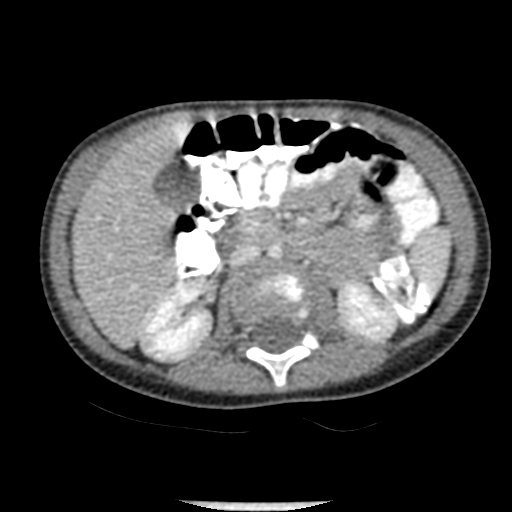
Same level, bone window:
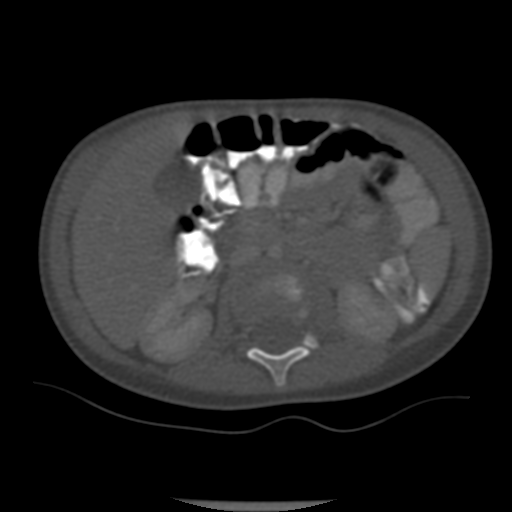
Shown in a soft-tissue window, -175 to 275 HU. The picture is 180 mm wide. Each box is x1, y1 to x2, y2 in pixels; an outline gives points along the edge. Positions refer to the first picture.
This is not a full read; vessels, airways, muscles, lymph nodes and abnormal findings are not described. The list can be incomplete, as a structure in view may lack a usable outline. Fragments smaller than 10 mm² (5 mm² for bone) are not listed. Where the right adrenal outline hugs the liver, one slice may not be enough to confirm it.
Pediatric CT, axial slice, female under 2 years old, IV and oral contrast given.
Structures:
Liver: outline [183, 120, 189, 124, 173, 155, 151, 181, 155, 199, 172, 215, 167, 234, 172, 277, 144, 303, 134, 340, 129, 346, 122, 347, 111, 340, 94, 320, 78, 287, 73, 254, 76, 217, 90, 184, 122, 146, 146, 133]
Right kidney: outline [194, 281, 214, 282, 216, 286, 214, 298, 208, 302, 200, 302, 212, 315, 211, 331, 207, 339, 196, 352, 176, 363, 161, 363, 148, 358, 143, 354, 138, 342, 138, 328, 146, 307, 164, 290]
Gallbladder: outline [176, 160, 184, 160, 195, 166, 200, 177, 200, 190, 197, 199, 191, 205, 180, 210, 171, 209, 165, 205, 158, 197, 154, 187, 154, 182, 161, 171, 169, 163]
Large intestine: outline [258, 112, 326, 118, 336, 122, 336, 126, 289, 164, 249, 159, 240, 165, 235, 171, 235, 182, 243, 211, 232, 216, 217, 237, 217, 270, 208, 277, 182, 279, 176, 271, 172, 223, 178, 213, 198, 200, 202, 190, 199, 167, 178, 154, 182, 140, 193, 124, 200, 120]; outline [393, 255, 399, 255, 403, 258, 417, 284, 430, 299, 426, 311, 409, 323, 403, 324, 399, 321, 396, 310, 380, 291, 374, 280, 374, 271, 378, 262]
Small intestine: outline [345, 127, 361, 128, 399, 147, 431, 188, 441, 209, 440, 222, 417, 232, 406, 246, 391, 244, 372, 221, 360, 193, 340, 183, 293, 193, 272, 209, 246, 208, 238, 182, 238, 172, 243, 166, 251, 162, 264, 166, 289, 166, 333, 132]
Left kidney: outline [346, 279, 355, 279, 362, 282, 393, 308, 396, 316, 396, 328, 384, 342, 377, 345, 360, 343, 354, 340, 342, 326, 337, 311, 337, 298, 338, 289]
Spleen: outline [440, 227, 445, 227, 449, 231, 451, 235, 451, 246, 441, 283, 435, 294, 430, 296, 408, 265, 408, 251, 415, 239, 422, 232, 431, 228]
Bones: outline [307, 335, 310, 335, 315, 339, 317, 342, 317, 346, 314, 348, 310, 348, 310, 352, 308, 355, 295, 361, 288, 367, 285, 373, 285, 382, 281, 386, 276, 385, 274, 377, 264, 365, 249, 358, 246, 355, 246, 352, 253, 347, 257, 347, 269, 354, 282, 354, 295, 346, 301, 345, 302, 341]; x1=284 y1=276 x2=301 y2=298
Skin surface: outline [301, 100, 356, 101, 395, 110, 431, 129, 462, 162, 481, 199, 490, 237, 490, 270, 485, 294, 463, 334, 439, 358, 400, 382, 372, 393, 320, 402, 245, 409, 191, 407, 132, 391, 92, 369, 76, 354, 59, 330, 46, 301, 39, 268, 39, 239, 46, 201, 70, 153, 106, 124, 155, 106, 180, 102, 274, 103]